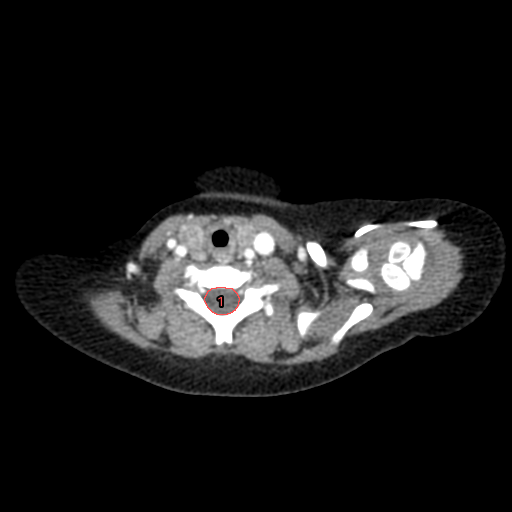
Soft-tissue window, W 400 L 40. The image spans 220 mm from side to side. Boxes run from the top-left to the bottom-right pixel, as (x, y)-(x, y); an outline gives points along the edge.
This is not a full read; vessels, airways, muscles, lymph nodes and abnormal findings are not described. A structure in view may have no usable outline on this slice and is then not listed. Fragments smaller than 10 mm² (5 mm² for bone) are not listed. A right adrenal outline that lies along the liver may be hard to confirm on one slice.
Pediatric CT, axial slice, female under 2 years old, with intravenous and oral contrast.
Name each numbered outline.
1: spinal canal
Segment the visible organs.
Spinal canal: (204, 287)-(239, 314). The esophagus is at (211, 250)-(233, 263). Skeleton: outline (266, 285) (276, 285) (277, 288) (270, 293) (263, 294) (260, 297) (263, 305) (236, 323) (231, 331) (230, 342) (223, 341) (219, 344) (216, 342) (216, 331) (212, 324) (189, 307) (176, 292) (177, 289) (196, 292) (213, 313) (227, 315) (234, 311) (242, 302) (244, 299) (244, 292) (248, 288) (261, 288); (185, 265)-(247, 291); (298, 312)-(316, 334); (307, 242)-(326, 266); outline (363, 303) (368, 303) (371, 305) (371, 312) (366, 317) (350, 326) (342, 336) (337, 341) (335, 341) (333, 339) (334, 335) (349, 319) (353, 311); (348, 279)-(373, 291); (352, 250)-(367, 271); (382, 242)-(424, 289). Outer skin contour at outline (225, 167) (253, 170) (300, 200) (444, 198) (472, 205) (488, 214) (505, 236) (510, 249) (507, 267) (488, 306) (467, 326) (446, 335) (403, 344) (322, 385) (275, 396) (196, 395) (159, 387) (73, 349) (45, 330) (27, 312) (17, 291) (17, 276) (27, 261) (46, 254) (85, 253) (119, 239) (203, 177).